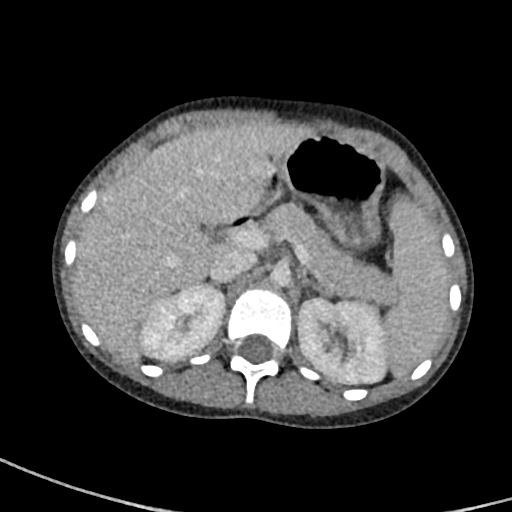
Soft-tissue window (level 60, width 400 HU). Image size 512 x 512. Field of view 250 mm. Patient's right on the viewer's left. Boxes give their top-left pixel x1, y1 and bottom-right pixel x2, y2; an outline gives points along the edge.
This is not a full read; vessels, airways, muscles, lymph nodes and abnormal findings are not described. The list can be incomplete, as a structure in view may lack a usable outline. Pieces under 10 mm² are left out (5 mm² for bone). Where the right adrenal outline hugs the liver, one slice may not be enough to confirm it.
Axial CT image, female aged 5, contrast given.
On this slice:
Spinal canal at x1=242 y1=334 x2=270 y2=362. Liver: outline [246, 125, 292, 126, 314, 131, 295, 141, 270, 171, 255, 207, 234, 215, 224, 223, 199, 225, 204, 234, 233, 248, 211, 261, 203, 279, 176, 289, 152, 304, 139, 327, 138, 359, 128, 360, 119, 356, 94, 331, 75, 298, 76, 255, 92, 209, 112, 184, 166, 142, 186, 134]. Spleen: outline [397, 193, 410, 197, 428, 217, 448, 269, 447, 314, 441, 335, 432, 351, 402, 376, 394, 376, 389, 370, 383, 325, 385, 314, 399, 300, 393, 269, 394, 240, 389, 223, 389, 201]. The stomach is at outline [313, 134, 326, 134, 349, 142, 373, 155, 383, 167, 385, 180, 377, 206, 381, 235, 368, 249, 357, 251, 341, 244, 320, 212, 296, 196, 284, 181, 282, 192, 275, 201, 268, 204, 263, 201, 271, 173, 299, 140]. The pancreas is at outline [284, 203, 299, 205, 337, 249, 390, 276, 397, 289, 395, 303, 387, 306, 340, 295, 319, 282, 308, 263, 305, 247, 292, 232, 285, 227, 267, 230, 263, 226, 270, 211]. Duodenum: x1=229 y1=213 x2=253 y2=228. The left adrenal gland is at x1=302 y1=279 x2=328 y2=295. The right kidney is at outline [197, 284, 212, 286, 224, 297, 223, 320, 212, 338, 197, 352, 176, 361, 165, 361, 144, 354, 139, 345, 140, 331, 152, 307, 160, 300]. Left kidney: outline [318, 298, 331, 303, 361, 302, 378, 314, 382, 323, 386, 364, 381, 379, 366, 384, 343, 383, 324, 375, 304, 356, 298, 340, 299, 311, 303, 302]. Bones: x1=65 y1=241 x2=76 y2=264; x1=81 y1=191 x2=96 y2=211; x1=82 y1=324 x2=99 y2=345; x1=141 y1=365 x2=161 y2=376; x1=191 y1=355 x2=209 y2=364; outline [256, 289, 274, 293, 286, 303, 289, 309, 290, 331, 283, 348, 262, 333, 251, 333, 233, 339, 228, 334, 229, 320, 236, 301, 248, 290]; outline [234, 356, 239, 356, 254, 365, 270, 360, 273, 360, 277, 364, 277, 371, 273, 375, 265, 374, 257, 380, 253, 389, 252, 400, 250, 402, 246, 400, 248, 392, 247, 380, 245, 375, 241, 371, 234, 370, 231, 367, 231, 361]; x1=301 y1=367 x2=318 y2=379; x1=344 y1=389 x2=366 y2=400; x1=412 y1=360 x2=430 y2=379; x1=442 y1=234 x2=454 y2=256; x1=449 y1=285 x2=460 y2=309. Skin surface at outline [229, 94, 321, 100, 367, 112, 397, 129, 414, 145, 453, 206, 467, 239, 473, 269, 469, 323, 459, 350, 444, 374, 421, 398, 398, 413, 372, 423, 330, 429, 292, 427, 254, 419, 181, 415, 144, 403, 111, 384, 90, 366, 68, 334, 54, 292, 52, 248, 60, 217, 76, 187, 101, 158, 150, 118, 183, 102].